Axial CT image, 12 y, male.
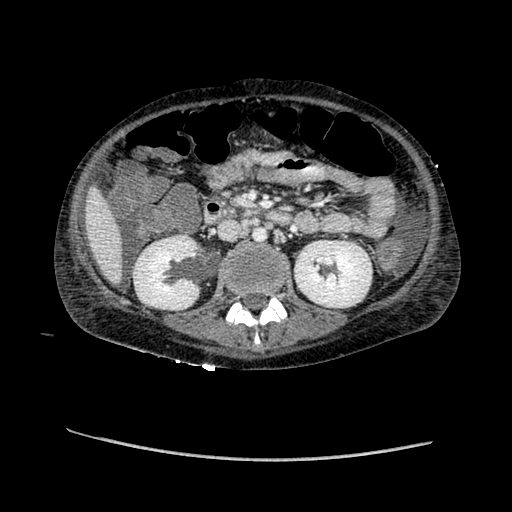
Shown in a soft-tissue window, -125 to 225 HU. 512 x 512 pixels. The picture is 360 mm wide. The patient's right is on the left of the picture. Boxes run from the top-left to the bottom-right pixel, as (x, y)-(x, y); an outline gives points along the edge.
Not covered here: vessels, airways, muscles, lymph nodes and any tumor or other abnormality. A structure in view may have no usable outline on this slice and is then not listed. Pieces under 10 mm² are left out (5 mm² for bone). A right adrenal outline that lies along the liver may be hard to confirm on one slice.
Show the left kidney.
Outline (322, 239) (354, 242) (367, 252) (372, 265) (371, 284) (365, 297) (356, 305) (347, 308) (324, 307) (309, 300) (298, 288) (294, 279) (296, 258) (307, 244); 22.4 cm².
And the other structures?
- Liver: (84, 183)-(122, 283); 12.2 cm²
- Large intestine: outline (226, 101) (289, 102) (358, 114) (381, 131) (399, 166) (388, 176) (365, 176) (335, 165) (298, 141) (275, 139) (259, 132) (236, 135) (228, 157) (218, 164) (205, 164) (191, 154) (173, 163) (151, 158) (145, 169) (151, 174) (172, 178) (168, 190) (177, 183) (187, 183) (195, 188) (201, 221) (193, 233) (167, 231) (149, 240) (141, 240) (135, 218) (119, 220) (106, 200) (114, 182) (114, 169) (123, 137) (136, 126) (162, 114); (374, 236)-(403, 271); 91.7 cm²
- Right kidney: outline (175, 235) (194, 238) (201, 254) (174, 262) (170, 267) (171, 277) (174, 280) (180, 278) (195, 280) (199, 284) (199, 297) (192, 306) (180, 311) (147, 307) (139, 301) (134, 291) (132, 282) (134, 264) (147, 245) (160, 238); 19.1 cm²
- Duodenum: outline (215, 196) (225, 201) (234, 210) (278, 210) (292, 214) (292, 220) (288, 224) (283, 225) (260, 217) (233, 216) (217, 223) (207, 224) (203, 218) (203, 206) (208, 199); 6.1 cm²
- Small intestine: outline (245, 148) (265, 152) (289, 149) (300, 158) (318, 160) (360, 177) (390, 178) (394, 186) (395, 213) (389, 228) (376, 240) (350, 232) (300, 231) (294, 217) (305, 209) (319, 217) (332, 212) (355, 215) (365, 212) (367, 198) (362, 193) (351, 192) (330, 180) (285, 186) (256, 180) (258, 170) (254, 168) (245, 179) (212, 190) (206, 182) (203, 168) (221, 165); 35.4 cm²
- Pancreas: (229, 196)-(257, 208); 1.2 cm²
- Bones: outline (236, 303) (238, 303) (243, 310) (249, 312) (254, 319) (255, 321) (251, 325) (248, 326) (241, 322) (235, 324) (233, 322) (229, 322) (226, 319) (231, 307); (260, 298)-(286, 324)
- Skin surface: outline (248, 78) (307, 80) (331, 86) (380, 109) (423, 147) (443, 183) (461, 261) (455, 293) (433, 324) (321, 363) (284, 369) (240, 370) (210, 369) (137, 351) (96, 337) (72, 319) (56, 284) (54, 240) (64, 194) (81, 159) (107, 131) (154, 100) (181, 90) (221, 86)